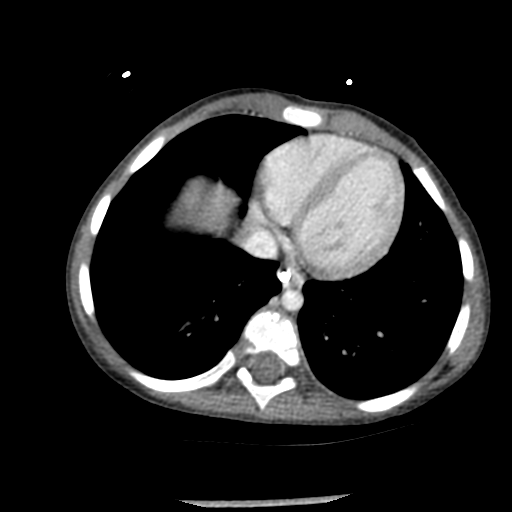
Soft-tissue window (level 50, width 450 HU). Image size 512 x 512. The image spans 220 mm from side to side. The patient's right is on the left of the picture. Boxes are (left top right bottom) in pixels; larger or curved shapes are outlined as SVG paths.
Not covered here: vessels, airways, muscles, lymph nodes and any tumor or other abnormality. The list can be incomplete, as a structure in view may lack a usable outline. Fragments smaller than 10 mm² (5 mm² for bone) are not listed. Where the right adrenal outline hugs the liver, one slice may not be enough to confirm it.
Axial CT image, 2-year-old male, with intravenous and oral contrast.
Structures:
Right lung: outline M233 114L287 124L291 127V136L261 157L245 197L220 175L192 173L182 179L159 209L157 223L165 236L177 242L189 238L220 240L253 258L275 262L277 266L273 272L280 288L247 318L234 343L214 365L188 377H155L126 359L102 330L90 279L96 240L112 201L169 142L202 122Z with a hole M193 313H205L206 317L201 322L194 321V330L187 338L184 331L179 333L177 330Z
Liver: outline M193 181H200L222 187L235 198L236 203L228 210L226 226L223 230L216 231L199 227L191 222L184 214L181 206V198L186 188Z
Vertebral canal: outline M267 350L273 352L279 357L283 362L284 371L281 377L273 383L260 384L254 379L250 372L249 364L257 354Z
Heart: outline M312 133L334 134L376 146L393 157L401 175L403 204L389 247L376 262L348 277L321 279L308 273L282 238L258 221L250 210L256 177L265 157L281 144Z
Esophagus: (277 268 295 286)
Left lung: outline M402 165L409 167L441 211L457 244L462 278L459 309L441 352L422 375L390 393L365 399L347 397L316 376L304 351L300 338L304 285L310 280H350L367 272L388 254L404 216L406 182Z
Bone: (79 264 92 314); (90 195 109 234); (129 136 163 171); outline M229 352L232 353L234 358V361L229 368L212 383L187 391L164 392L155 390L139 381L132 374L136 373L150 378L166 381L193 378L208 372L216 367Z; outline M241 368H245L251 376V382L255 386H275L285 378H291L294 383V386L277 393L271 397L262 408L255 397L238 377L237 373Z; outline M267 311L271 313L276 312L291 323L297 341L295 347L299 359L297 363L293 365L288 364L270 349L257 352L247 351L245 345L248 339L245 335L246 328L256 315Z; (283 107 321 126); outline M412 388L414 389L413 392L407 398L387 409L380 411H367L359 407V405L364 402L395 394L403 390Z; outline M420 167L424 168L433 182L443 201L445 207L444 209L434 200L414 172L416 168Z; (448 306 469 352); (460 240 473 279)
Body surface (skin): outline M242 88L269 89L350 104L387 120L422 149L446 180L469 219L481 247L488 277L490 315L487 334L469 369L423 404L388 419L347 426L273 425L197 415L158 405L132 392L106 373L84 346L68 304L66 273L72 241L90 203L130 152L158 126L205 98Z